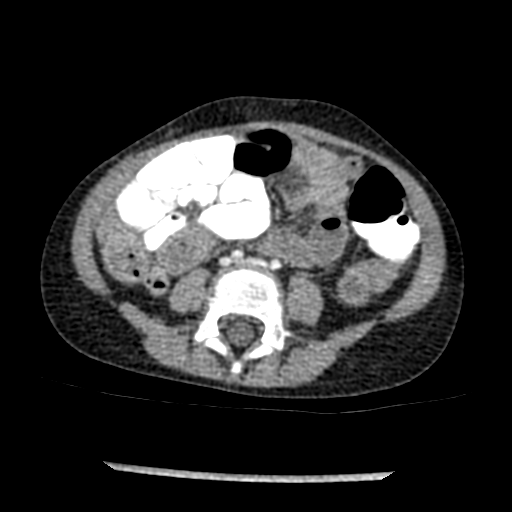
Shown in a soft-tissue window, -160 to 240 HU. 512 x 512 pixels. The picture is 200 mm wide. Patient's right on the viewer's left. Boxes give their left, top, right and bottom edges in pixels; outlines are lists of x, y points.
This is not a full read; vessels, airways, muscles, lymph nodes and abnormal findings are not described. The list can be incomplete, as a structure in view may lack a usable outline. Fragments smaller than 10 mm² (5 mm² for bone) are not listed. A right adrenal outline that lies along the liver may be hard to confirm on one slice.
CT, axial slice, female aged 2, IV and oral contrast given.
Structures:
Small bowel: outline (268, 126) (284, 128) (338, 153) (337, 172) (348, 182) (358, 180) (371, 164) (378, 164) (394, 174) (405, 190) (419, 225) (419, 237) (412, 251) (400, 257) (383, 256) (352, 235) (341, 256) (333, 263) (321, 266) (297, 267) (284, 259) (263, 256) (252, 242) (242, 241) (222, 247) (181, 273) (172, 273) (158, 263) (151, 255) (142, 232) (116, 210) (116, 197) (126, 184) (144, 166) (180, 143)
Large bowel: outline (109, 209) (121, 222) (137, 231) (152, 263) (167, 275) (169, 286) (165, 294) (154, 295) (138, 284) (118, 283) (110, 279) (104, 272) (94, 233) (99, 220); left=337, top=256, right=400, bottom=307; left=341, top=154, right=361, bottom=178
Bone: outline (241, 269) (256, 271) (273, 281) (278, 294) (277, 302) (281, 308) (280, 317) (285, 322) (287, 332) (280, 349) (273, 347) (268, 354) (258, 357) (249, 355) (262, 344) (265, 324) (251, 314) (231, 311) (217, 319) (216, 337) (225, 347) (225, 353) (206, 345) (205, 339) (198, 341) (195, 338) (210, 309) (212, 299) (216, 297) (216, 286) (220, 279) (230, 272)
Body surface (skin): outline (232, 96) (305, 98) (332, 104) (354, 114) (406, 158) (431, 183) (445, 203) (463, 252) (463, 297) (455, 328) (445, 348) (417, 377) (391, 389) (343, 399) (260, 399) (150, 377) (108, 365) (77, 351) (54, 328) (42, 299) (40, 264) (50, 227) (68, 195) (99, 164) (142, 136) (197, 106)